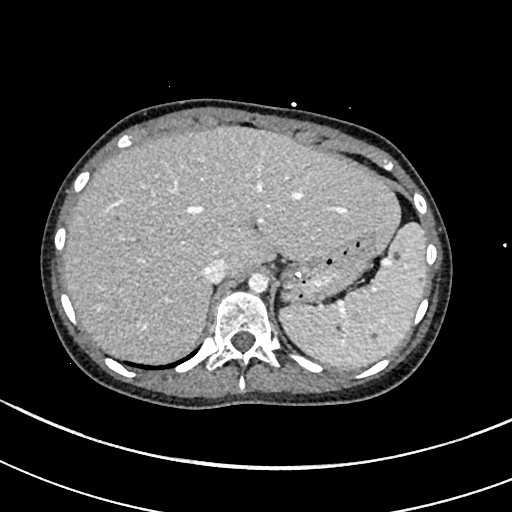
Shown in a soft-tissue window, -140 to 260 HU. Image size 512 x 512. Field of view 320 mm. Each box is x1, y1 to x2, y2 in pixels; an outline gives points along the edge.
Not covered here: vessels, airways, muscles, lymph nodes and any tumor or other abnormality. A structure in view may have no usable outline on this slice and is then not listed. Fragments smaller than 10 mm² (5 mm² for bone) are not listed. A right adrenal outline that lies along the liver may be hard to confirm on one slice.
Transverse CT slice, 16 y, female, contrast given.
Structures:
| Label | Position |
|---|---|
| Liver | outline [225, 125, 281, 134, 360, 168, 384, 183, 394, 194, 400, 208, 399, 223, 389, 243, 378, 255, 375, 253, 375, 236, 367, 233, 317, 259, 297, 261, 277, 254, 269, 261, 231, 276, 228, 276, 228, 263, 224, 258, 212, 259, 203, 267, 202, 274, 213, 288, 203, 327, 189, 351, 163, 364, 141, 363, 112, 355, 85, 330, 68, 292, 64, 250, 74, 207, 93, 175, 118, 152, 162, 136] |
| Spinal canal | x1=232 y1=331 x2=254 y2=351 |
| Spleen | outline [409, 222, 417, 223, 423, 232, 425, 273, 417, 309, 399, 342, 375, 362, 352, 369, 337, 369, 306, 354, 285, 333, 278, 310, 300, 304, 329, 304, 368, 283, 386, 257, 397, 231] |
| Stomach | outline [370, 235, 373, 237, 373, 257, 364, 271, 350, 285, 337, 293, 315, 301, 290, 303, 283, 300, 280, 270, 285, 264, 305, 264, 322, 260, 349, 243] |
| Bones | x1=55 y1=228 x2=65 y2=249; x1=61 y1=294 x2=75 y2=323; x1=74 y1=172 x2=89 y2=191; x1=105 y1=358 x2=134 y2=377; x1=118 y1=135 x2=130 y2=147; outline [237, 292, 252, 294, 264, 305, 271, 328, 269, 338, 271, 340, 275, 338, 279, 344, 277, 348, 271, 350, 278, 365, 252, 356, 247, 363, 242, 358, 230, 358, 208, 369, 210, 359, 208, 355, 190, 369, 178, 372, 176, 367, 192, 358, 206, 338, 214, 338, 217, 307, 223, 299] with a hole [246, 329, 255, 336, 256, 340, 242, 355, 231, 344, 230, 338, 237, 331]; x1=292 y1=355 x2=321 y2=372; x1=356 y1=360 x2=388 y2=377; x1=414 y1=194 x2=426 y2=213; x1=415 y1=300 x2=427 y2=323; x1=426 y1=244 x2=436 y2=264 |
| Skin surface | outline [192, 98, 221, 98, 270, 107, 283, 106, 352, 122, 388, 140, 415, 169, 443, 221, 453, 271, 449, 300, 437, 336, 423, 360, 398, 385, 369, 399, 336, 405, 247, 402, 211, 409, 177, 409, 127, 397, 101, 385, 68, 354, 50, 317, 40, 276, 42, 236, 56, 194, 74, 165, 117, 122, 150, 106] |